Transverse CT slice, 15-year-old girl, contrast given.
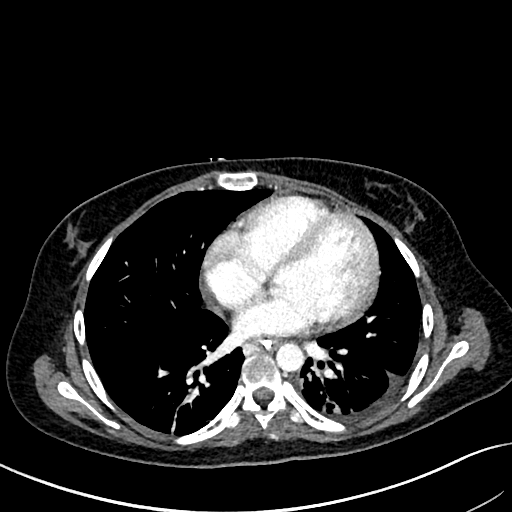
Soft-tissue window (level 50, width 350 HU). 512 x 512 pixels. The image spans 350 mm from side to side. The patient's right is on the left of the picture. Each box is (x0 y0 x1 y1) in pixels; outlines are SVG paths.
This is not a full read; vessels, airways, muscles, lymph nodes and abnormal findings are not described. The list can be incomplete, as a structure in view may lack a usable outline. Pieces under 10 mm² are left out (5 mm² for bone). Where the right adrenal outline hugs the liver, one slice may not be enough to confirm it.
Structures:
Spinal canal: (252 387 274 405). The right lung is at outline M254 188L263 189L265 196L216 236L205 252L199 275L204 305L228 327L221 343L200 364L208 365L240 348L244 358L233 394L212 419L191 433H163L142 425L112 400L92 363L84 324V305L90 281L117 236L158 202L185 191H245Z; 129.0 cm². Left lung: outline M368 221L388 233L415 278L421 304L417 349L408 371L395 376L385 392L367 407L349 413L337 408L329 413L319 411L306 401L302 393L304 381L300 372L309 358L314 363L325 362L329 358L318 339L357 320L376 295L379 255Z with a hole M326 364L333 371L330 378L317 373Z; 52.3 cm². The heart is at outline M286 194L315 196L334 202L354 214L367 227L378 253V288L366 311L335 331L303 338L272 334L250 336L233 327L206 303L200 289L202 265L213 241L241 214L261 200Z; 95.9 cm². The esophagus is at (257 336 279 355); 1.5 cm². The right breast is at (61 210 94 267); 6.4 cm². Left breast at outline M369 177L392 178L400 181L407 187L426 217L416 232L411 235L404 233L394 213L365 194L363 189L364 179Z; 9.1 cm². Bones at outline M63 381L68 383L77 394L101 416L110 421L115 422L119 427L115 428L111 425H108L79 400L63 396L58 391V384Z; (74 311 84 343); outline M84 360H86L93 368L101 383L105 397L112 406V408L100 399L87 380L82 364Z; outline M109 239H111V241L103 258L90 278L87 279L86 273L91 261L100 248Z; outline M276 371L279 373L282 384L284 382L289 383L313 410L340 424L343 429L329 431L318 429L304 419L295 421L290 410L293 404L285 396L283 398L285 403L283 408L275 412L269 410L268 405L275 394L272 389L263 385L251 393L252 399L259 406L257 411L245 410L243 408L245 398L242 396L233 411L238 418L235 425L226 426L211 437L196 442L183 444L177 441L207 425L229 402L237 387L240 385L244 388L246 386L243 374L251 383L258 382L264 376L270 382Z; (219 173 256 190); (256 414 273 428); outline M396 239L399 240L413 255L419 270L417 275L415 274L401 253L396 243Z; outline M424 355L427 356V366L424 374L416 388L406 398L402 399L407 391L411 376L418 362Z; outline M461 341H465L468 345L466 352L459 357L451 359L443 367L438 378L431 388L414 405L410 407L408 405L410 400L415 395L423 391L433 381L454 345Z; (422 304 433 336). Skin surface: outline M283 157L324 158L371 166L406 178L431 194L452 219L472 262L510 302V384L390 443L348 455L272 465H236L217 469L147 465L81 449L44 433L28 422L10 396L6 360L28 295L36 259L59 222L86 200L154 170L220 158Z.